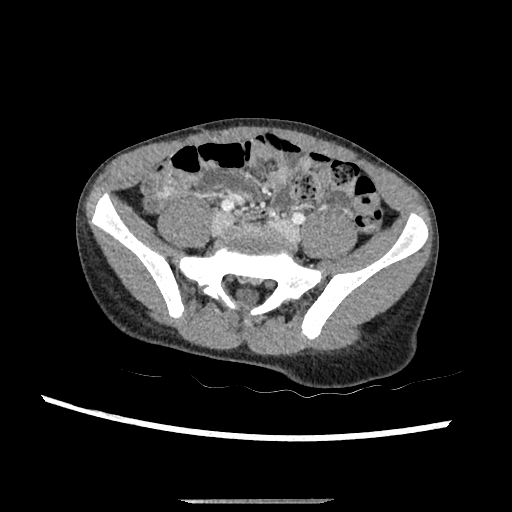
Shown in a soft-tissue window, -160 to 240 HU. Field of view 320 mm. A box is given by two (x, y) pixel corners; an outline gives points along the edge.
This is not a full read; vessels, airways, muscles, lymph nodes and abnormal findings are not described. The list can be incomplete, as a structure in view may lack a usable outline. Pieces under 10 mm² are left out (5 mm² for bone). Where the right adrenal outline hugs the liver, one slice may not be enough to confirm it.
Axial CT, male, 10 years old, contrast-enhanced.
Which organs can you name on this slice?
Small bowel and large bowel.
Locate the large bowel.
At (242, 207)-(269, 222); outline (333, 158) (356, 163) (374, 182) (380, 197) (379, 206) (383, 212) (381, 225) (375, 233) (360, 233) (349, 215) (338, 206) (321, 204) (313, 209) (295, 201) (288, 184) (292, 173) (301, 168) (328, 165).
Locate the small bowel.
Outline (265, 131) (331, 157) (327, 163) (301, 166) (289, 174) (286, 184) (295, 204) (291, 212) (278, 212) (267, 201) (251, 202) (239, 194) (230, 194) (218, 204) (211, 204) (200, 195) (189, 195) (155, 214) (149, 214) (142, 208) (142, 178) (179, 147) (207, 141) (240, 141).
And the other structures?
- Bone: outline (104, 194) (107, 194) (116, 213) (130, 233) (146, 247) (160, 255) (168, 264) (183, 306) (183, 311) (178, 317) (173, 317) (169, 314) (160, 289) (142, 261) (119, 240) (93, 223) (92, 218) (95, 207); outline (223, 248) (228, 252) (249, 256) (284, 253) (299, 266) (319, 271) (320, 279) (299, 297) (286, 298) (272, 309) (252, 314) (251, 311) (263, 304) (274, 292) (278, 283) (271, 278) (227, 273) (222, 276) (220, 285) (234, 305) (230, 307) (219, 295) (216, 298) (206, 293) (204, 289) (207, 285) (200, 285) (188, 277) (180, 267) (180, 260) (184, 257) (208, 258); outline (413, 213) (423, 220) (427, 228) (428, 234) (423, 244) (408, 256) (381, 268) (354, 288) (329, 315) (315, 337) (309, 338) (304, 334) (301, 326) (304, 317) (330, 280) (336, 274) (363, 269) (385, 255) (397, 241)
- Body surface (skin): outline (231, 118) (290, 120) (324, 129) (384, 161) (409, 179) (428, 199) (435, 215) (439, 241) (435, 273) (414, 352) (396, 373) (353, 387) (310, 388) (263, 367) (133, 339) (121, 332) (97, 304) (84, 276) (76, 241) (78, 202) (91, 176) (109, 158) (130, 146) (183, 128)